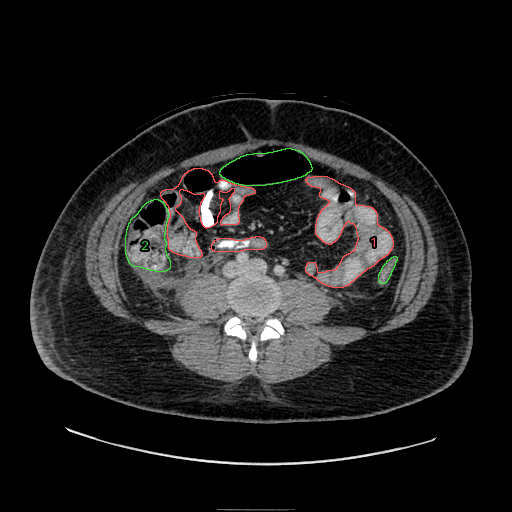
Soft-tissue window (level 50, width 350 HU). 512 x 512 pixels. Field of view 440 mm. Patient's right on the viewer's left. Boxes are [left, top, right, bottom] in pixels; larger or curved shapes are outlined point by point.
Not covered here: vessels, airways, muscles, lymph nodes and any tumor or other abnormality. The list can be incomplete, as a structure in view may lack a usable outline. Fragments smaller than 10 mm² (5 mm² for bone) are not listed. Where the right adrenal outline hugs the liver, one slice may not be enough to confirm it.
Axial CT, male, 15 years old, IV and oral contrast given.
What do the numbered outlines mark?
1: small intestine
2: large intestine
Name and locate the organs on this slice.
- Small intestine: outline 193,168 208,170 216,182 222,179 255,190 255,193 246,195 239,205 239,222 221,225 220,220 230,210 228,199 234,189 227,192 220,191 219,197 223,200 217,222 206,228 200,221 198,211 204,194 193,194 182,189 179,191 181,202 175,209 187,225 196,232 195,239 202,253 200,257 180,255 169,250 167,224 170,212 160,196 162,190 177,186 184,173; [210, 236, 266, 251]; outline 313,176 327,176 350,187 355,192 355,203 372,207 377,213 377,223 390,233 393,240 393,246 387,255 343,287 325,285 305,271 308,262 315,262 318,272 335,269 342,257 355,248 358,238 355,226 348,221 339,237 331,244 323,242 316,235 316,219 329,201 319,196 318,187 306,182 307,177
- Large intestine: outline 153,199 162,201 168,212 164,238 166,241 166,254 170,260 170,268 165,271 155,271 133,266 128,262 125,254 125,235 130,219 146,202; outline 285,148 302,152 311,164 311,171 295,179 265,185 242,185 229,181 219,174 223,166 240,156 272,152; outline 393,256 397,257 395,265 387,281 385,283 381,283 378,281 378,274 386,261
- Bones: outline 233,317 239,319 240,322 238,324 245,332 245,338 243,339 236,335 229,335 225,331 225,325 229,319; [249, 344, 256, 360]; [261, 319, 283, 340]
- Skin surface: outline 236,96 295,98 356,112 392,132 433,175 459,221 471,263 473,342 463,371 448,387 416,403 372,417 243,423 238,420 196,419 132,407 87,391 58,376 44,364 30,329 30,292 44,244 72,194 107,156 147,126 184,108